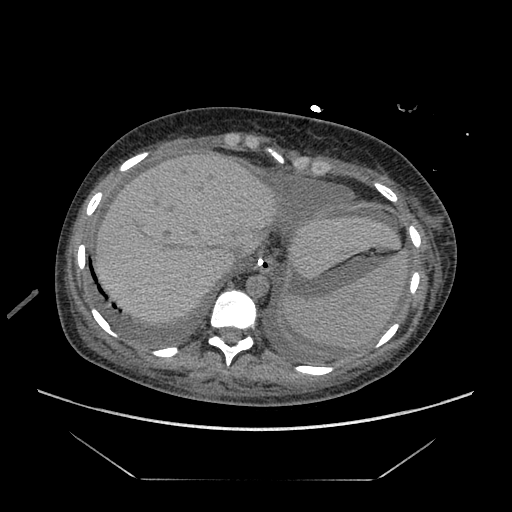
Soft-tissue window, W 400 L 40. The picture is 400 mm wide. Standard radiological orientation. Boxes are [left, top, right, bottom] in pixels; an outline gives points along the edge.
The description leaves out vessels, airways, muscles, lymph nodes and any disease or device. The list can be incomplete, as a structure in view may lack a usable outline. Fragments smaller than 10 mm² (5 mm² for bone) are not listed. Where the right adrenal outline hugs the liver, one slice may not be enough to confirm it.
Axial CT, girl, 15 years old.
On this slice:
- Liver: outline 193,155 225,158 252,174 273,192 277,200 277,216 265,235 233,259 185,320 175,325 156,325 122,309 102,286 97,268 100,225 116,196 134,180 162,163; outline 340,217 361,217 379,222 392,230 400,245 397,249 366,247 312,277 304,275 294,265 289,252 295,229 307,222; 154.8 cm²
- Spinal canal: [220, 326, 241, 342]
- Esophagus: [252, 254, 274, 273]; 2.2 cm²
- Spleen: outline 400,251 408,253 401,295 387,321 366,344 352,350 340,349 308,339 290,327 282,304 284,296 291,294 314,298 326,294 351,283; 40.5 cm²
- Bones: [78, 246, 85, 267]; outline 98,193 101,195 101,198 94,210 89,214 87,212 88,204 90,200; outline 94,310 105,320 112,333 106,331 96,321 92,312; outline 141,154 145,154 145,156 138,162 127,169 121,168 127,160; [155, 348, 176, 357]; outline 213,337 217,337 230,347 235,346 241,340 248,337 252,340 252,344 248,348 240,350 236,353 230,362 227,363 226,356 223,351 217,346 210,343 209,340; [212, 291, 255, 327]; [273, 153, 281, 161]; [297, 366, 330, 375]; outline 377,184 380,184 391,190 396,197 395,200 391,200 386,197 377,188; outline 394,325 396,325 397,328 393,335 385,342 379,345 378,343 382,336; [410, 227, 420, 245]; [410, 274, 419, 292]
- Skin surface: outline 217,106 315,115 364,132 404,156 440,200 455,237 453,282 427,334 399,365 383,377 352,393 315,403 279,407 226,405 186,399 136,383 89,361 69,342 56,303 56,254 64,220 87,174 108,148 138,126 175,112